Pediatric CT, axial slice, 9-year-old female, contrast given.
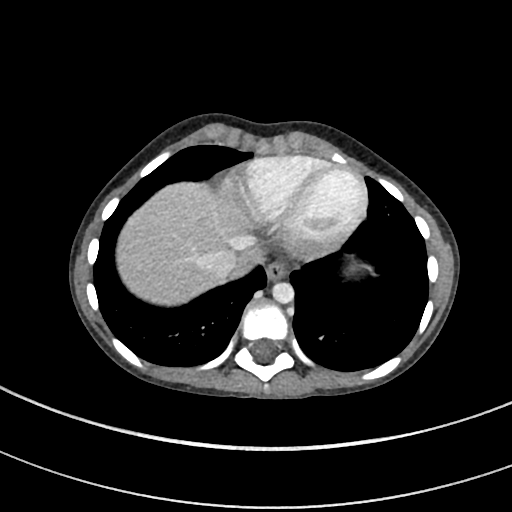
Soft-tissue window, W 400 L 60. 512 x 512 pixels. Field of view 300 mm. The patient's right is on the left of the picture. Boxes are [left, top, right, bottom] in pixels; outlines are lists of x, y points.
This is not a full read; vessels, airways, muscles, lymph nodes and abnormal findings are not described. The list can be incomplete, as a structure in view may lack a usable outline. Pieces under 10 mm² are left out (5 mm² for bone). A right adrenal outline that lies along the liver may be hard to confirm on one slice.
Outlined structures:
- Right lung: outline 192,146 222,146 244,152 248,157 203,179 165,184 125,219 113,248 114,269 121,285 137,300 164,309 186,305 210,290 245,277 258,267 265,273 265,284 253,292 229,341 217,356 195,365 162,365 137,355 113,333 100,310 94,284 94,264 104,224 121,200 144,177 181,150; about 45.4 cm² on this slice
- Liver: outline 178,182 201,182 214,187 266,254 243,275 214,285 182,303 167,305 147,301 125,284 118,269 116,248 129,217 162,189; about 43.7 cm² on this slice
- Heart: outline 278,154 311,156 341,164 358,172 365,182 367,208 363,219 335,250 304,263 289,262 271,251 232,208 217,185 220,176 230,167 256,157; about 40.6 cm² on this slice
- Spinal canal: [250, 339, 278, 362]
- Esophagus: [266, 262, 288, 281]; about 1.2 cm² on this slice
- Left lung: outline 367,178 377,182 402,204 423,239 427,257 427,301 413,336 397,354 372,367 342,371 317,363 301,348 293,327 295,290 290,275 295,270 335,255 335,273 342,283 353,285 363,280 362,270 371,261 356,251 346,251 344,247 367,218; about 55.3 cm² on this slice
- Stomach: [335, 257, 374, 283]; about 2.9 cm² on this slice
- Skeleton: [86, 284, 97, 309]; [87, 239, 98, 263]; [102, 198, 118, 219]; [113, 339, 141, 366]; outline 164,153 167,153 168,155 161,163 147,174 143,176 140,174 141,171 151,161; outline 231,342 231,350 225,359 211,368 201,368 219,357 227,349; outline 243,348 245,348 249,352 252,361 257,365 271,365 274,363 275,359 282,353 288,354 293,360 293,364 290,367 280,370 268,380 264,381 252,372 240,366 236,362 236,354; [244, 306, 287, 339]; outline 294,339 298,348 310,363 302,360 296,353 292,342; [332, 153, 345, 163]; outline 394,358 399,358 400,360 397,365 385,375 371,379 365,379 363,377 367,373 373,371; [379, 179, 403, 200]; [415, 216, 429, 238]; [420, 301, 432, 332]; [428, 256, 438, 281]
- Outer skin contour: outline 206,113 230,114 257,122 302,120 336,128 394,166 437,207 457,245 457,288 440,331 407,369 377,387 348,395 287,402 218,398 175,391 144,381 121,367 95,341 82,322 70,291 70,252 78,228 100,191 142,148 178,122